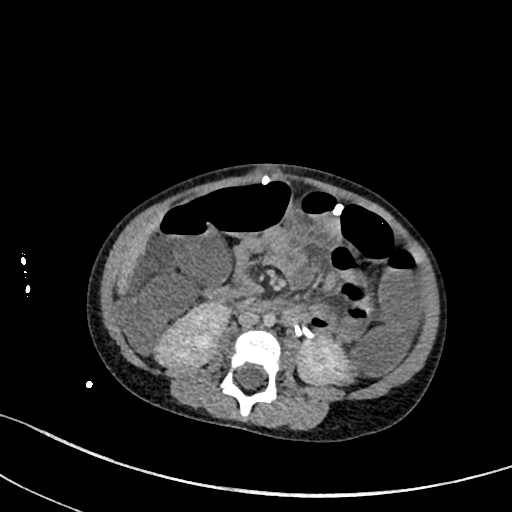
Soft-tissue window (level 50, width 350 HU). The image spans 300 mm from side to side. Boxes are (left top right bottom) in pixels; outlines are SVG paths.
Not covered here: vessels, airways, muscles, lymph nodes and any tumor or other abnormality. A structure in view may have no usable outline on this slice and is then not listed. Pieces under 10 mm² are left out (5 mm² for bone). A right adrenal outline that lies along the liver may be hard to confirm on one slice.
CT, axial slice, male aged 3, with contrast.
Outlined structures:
Large intestine: outline M273 179L288 181L293 190L290 207L282 222L254 236L226 234L224 237L232 258V270L227 281L219 286L205 287L197 299L157 336L151 353L146 357L138 355L118 326L112 305L129 292L140 256L143 266L151 272L170 273L177 269L176 254L158 229L161 214L171 206L212 188Z; outline M350 200L375 210L392 225L399 243L406 246L417 261L422 282V312L415 338L396 366L374 378L356 375L349 354L353 345L382 319L378 283L384 264L369 263L342 239L338 214L341 206Z
Liver: outline M157 212H159V216L154 225L146 234L139 249L137 261L129 287L123 295H120L116 290V282L120 266L128 245L140 226Z
Gallbladder: (142 232 176 271)
Right kidney: outline M207 302L224 304L232 311L211 357L204 363L183 368L163 366L154 355L153 350L156 342L179 318L196 306Z
Small intestine: outline M315 189L327 190L338 198L332 213L337 219L339 237L365 262L377 268L375 297L379 319L371 327L355 340L341 342L316 333L303 323L280 326L273 311L235 312L226 303L201 298L204 290L225 286L229 281L234 271L232 245L237 240L273 230L286 219L296 197Z
Left kidney: (297 335 354 385)
Skeleton: outline M247 332H266L270 334L279 346V356L274 377L275 397L268 402H255L250 407L248 413L243 415L240 411L239 401L224 391L222 387L224 379L230 375L232 383L247 397L263 392L267 388L270 380L269 374L259 363L245 361L237 366L232 364V359L236 353V343L240 336Z
Outer skin contour: outline M254 163L304 166L351 180L387 201L418 231L430 248L445 287V340L427 389L416 405L391 426L344 441L312 443L277 439L197 421L139 398L112 375L100 358L88 328L86 295L96 256L113 228L136 206L183 180L225 167Z